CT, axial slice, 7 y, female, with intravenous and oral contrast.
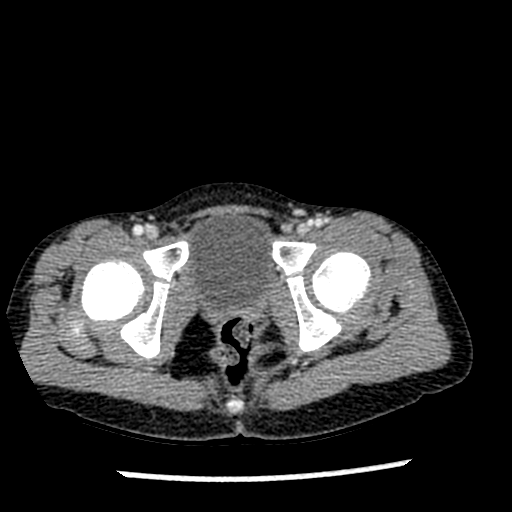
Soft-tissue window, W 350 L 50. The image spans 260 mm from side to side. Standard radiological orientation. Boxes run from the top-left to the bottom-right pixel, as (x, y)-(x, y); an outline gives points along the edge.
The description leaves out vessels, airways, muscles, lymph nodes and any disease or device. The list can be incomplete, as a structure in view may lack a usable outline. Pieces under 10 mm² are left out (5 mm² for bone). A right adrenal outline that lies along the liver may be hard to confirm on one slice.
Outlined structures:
[{"structure": "urinary bladder", "location": ["outline (226, 216) (248, 216) (266, 226) (270, 236) (270, 286) (265, 294) (253, 301) (217, 309) (211, 307) (200, 292) (192, 268) (189, 242) (192, 232) (200, 223)"]},
{"structure": "rectum", "location": ["outline (232, 314) (248, 315) (258, 325) (254, 343) (253, 364) (249, 378) (243, 390) (235, 394) (230, 394) (226, 391) (222, 371) (215, 355) (215, 343) (219, 325) (226, 317)"]},
{"structure": "right femoral head", "location": ["outline (114, 261) (126, 262) (136, 270) (143, 282) (143, 291) (135, 306) (127, 314) (112, 320) (92, 319) (87, 315) (82, 305) (84, 280) (90, 269) (95, 265)"]},
{"structure": "left femoral head", "location": ["outline (338, 253) (353, 254) (362, 259) (366, 263) (370, 275) (370, 285) (364, 296) (357, 303) (343, 311) (336, 311) (325, 306) (317, 298) (312, 282) (316, 269) (327, 258)"]},
{"structure": "other bones", "location": ["outline (157, 281) (169, 284) (169, 287) (167, 289) (159, 333) (159, 351) (156, 355) (147, 358) (135, 351) (121, 336) (120, 331) (125, 324) (148, 310) (153, 298) (154, 283)", "(143, 241)-(188, 281)", "(272, 241)-(316, 275)", "outline (300, 275) (303, 279) (303, 286) (310, 303) (317, 309) (334, 318) (341, 327) (340, 330) (325, 343) (316, 349) (308, 351) (304, 351) (299, 345) (299, 321) (287, 281) (290, 277)"]},
{"structure": "skin surface", "location": ["outline (217, 182) (255, 184) (303, 202) (368, 210) (410, 230) (435, 258) (465, 320) (472, 353) (466, 376) (448, 389) (366, 423) (324, 435) (280, 441) (158, 439) (100, 425) (50, 404) (24, 364) (8, 315) (14, 284) (32, 250) (48, 234) (71, 222) (98, 214) (146, 209) (190, 188)"]}]